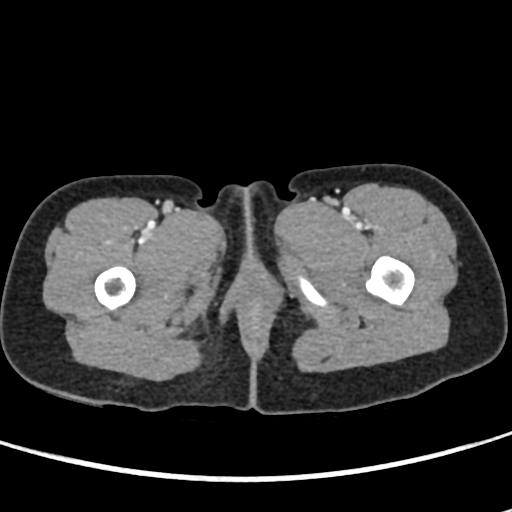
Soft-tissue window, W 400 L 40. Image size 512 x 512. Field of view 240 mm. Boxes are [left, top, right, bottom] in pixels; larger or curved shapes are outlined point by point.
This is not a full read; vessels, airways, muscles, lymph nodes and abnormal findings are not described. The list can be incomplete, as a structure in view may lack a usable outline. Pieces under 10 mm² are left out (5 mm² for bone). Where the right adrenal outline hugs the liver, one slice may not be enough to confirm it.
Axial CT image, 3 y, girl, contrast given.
Outlined structures:
- Right proximal femur: [94, 266, 136, 309]
- Left proximal femur: [365, 255, 415, 306]
- Other bones: [300, 278, 325, 305]
- Skin surface: outline 366,163 401,164 431,174 460,198 479,226 510,303 510,334 496,356 479,369 417,396 349,414 267,415 208,407 142,412 124,407 87,405 46,393 25,381 1,356 1,279 28,218 58,188 95,176 161,174 184,178 203,191 213,193 231,185 250,182 283,186 309,170